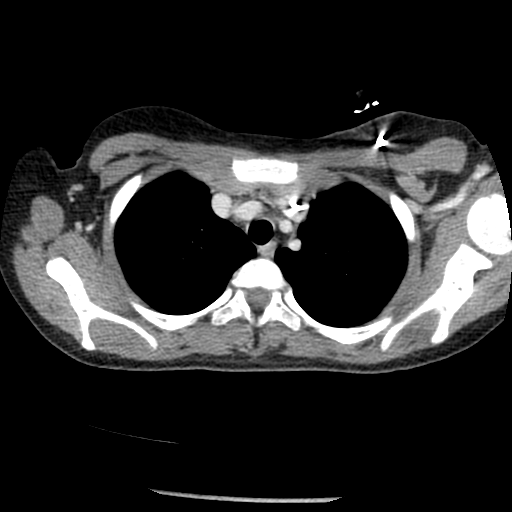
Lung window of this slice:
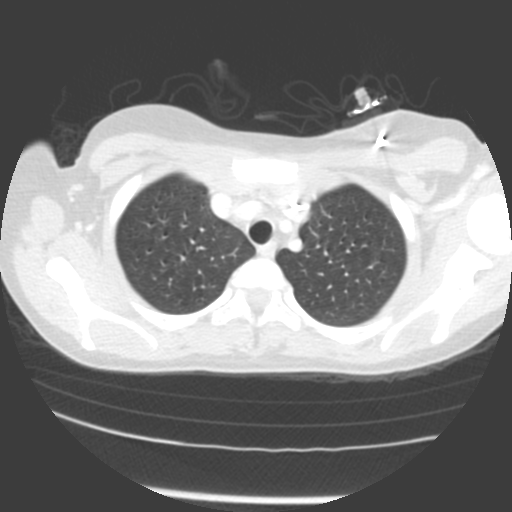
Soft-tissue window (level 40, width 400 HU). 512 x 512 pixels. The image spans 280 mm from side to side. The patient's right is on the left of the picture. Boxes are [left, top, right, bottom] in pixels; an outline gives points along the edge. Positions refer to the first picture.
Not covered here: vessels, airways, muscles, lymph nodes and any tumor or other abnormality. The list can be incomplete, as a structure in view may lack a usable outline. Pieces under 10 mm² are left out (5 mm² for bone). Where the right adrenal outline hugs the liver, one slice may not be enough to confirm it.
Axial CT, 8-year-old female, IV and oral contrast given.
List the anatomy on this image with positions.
The vertebral canal is at [246, 289, 269, 308]. The right lung is at outline 174,172 203,184 209,194 212,212 238,228 255,248 255,254 233,271 220,295 191,313 165,313 153,307 131,286 116,253 116,224 128,203 144,187; area 39.5 cm². Left lung: outline 349,183 364,188 391,211 403,232 407,259 391,296 370,319 355,325 328,325 315,319 296,300 294,288 275,258 276,252 282,248 292,252 302,248 298,229 308,219 310,205 324,192; area 38.6 cm². Esophagus at [257, 240, 275, 257]. The bone is at outline 59,257 65,260 79,276 90,302 107,312 139,326 155,340 155,347 129,326 97,316 93,317 87,325 88,335 94,347 92,349 84,347 82,345 83,334 78,315 71,305 63,286 46,271 48,262; outline 137,176 139,176 140,178 139,185 120,213 112,221 110,219 111,206 115,196 125,184; outline 228,289 231,291 228,298 230,300 238,290 243,294 249,307 249,315 247,316 245,311 239,308 239,314 235,317 223,323 214,323 213,314 215,310 211,309 193,318 190,323 181,328 168,330 145,318 135,307 136,304 160,314 186,316 203,310 217,300; [232, 159, 297, 183]; [232, 259, 283, 289]; outline 290,290 293,298 303,311 313,320 324,326 333,328 359,328 382,319 388,319 389,322 384,328 373,335 349,344 341,343 325,335 321,332 319,327 306,323 305,320 291,308 289,310 299,318 299,326 297,329 288,326 278,319 273,319 271,315 262,322 264,311 270,303 273,293 275,291 278,292 281,297 281,302 288,308 289,306 286,302 285,295; outline 461,244 465,244 488,259 491,266 474,272 474,290 453,313 448,323 447,335 438,342 432,341 441,317 433,307 406,322 395,333 387,347 383,349 382,341 388,330 405,320 441,287 446,265; outline 393,195 401,200 408,207 411,213 413,220 413,230 415,233 415,235 412,238 408,237 402,224 392,208 391,197; [467, 194, 510, 254]. The body surface (skin) is at outline 139,106 176,108 227,130 296,138 328,134 398,111 463,125 489,153 510,208 510,300 500,321 482,339 459,353 419,367 386,373 127,371 91,366 66,355 34,327 1,282 1,213 16,168 27,152 40,148 59,162 69,163 77,157 99,123 117,112.